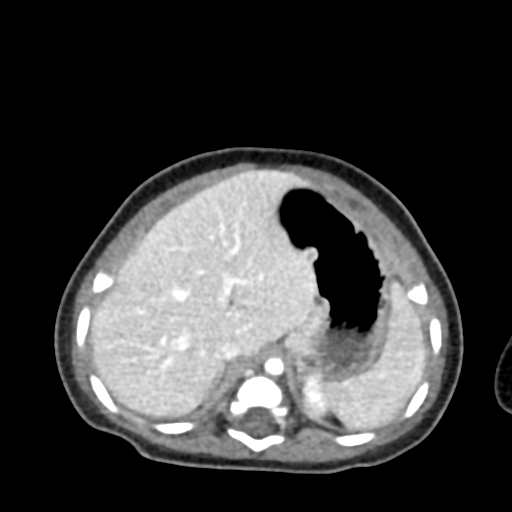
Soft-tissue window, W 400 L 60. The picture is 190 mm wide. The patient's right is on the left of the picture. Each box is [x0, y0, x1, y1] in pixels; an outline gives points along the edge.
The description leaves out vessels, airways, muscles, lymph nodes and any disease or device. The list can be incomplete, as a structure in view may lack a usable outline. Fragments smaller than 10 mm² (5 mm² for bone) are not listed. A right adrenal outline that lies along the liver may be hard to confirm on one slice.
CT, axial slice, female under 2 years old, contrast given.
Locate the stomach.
Outline 298,185 320,190 346,208 371,236 389,274 387,319 381,346 365,368 341,381 324,377 312,357 312,340 324,320 325,307 307,260 287,240 276,218 280,199 287,190.
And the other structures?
Spinal canal: [241, 407, 275, 438]
Liver: outline 251,170 281,170 296,175 302,181 281,194 274,207 273,218 285,241 307,264 314,291 311,310 295,327 262,347 233,358 224,358 198,404 190,412 180,416 159,416 126,407 109,392 94,368 89,341 94,312 124,261 167,212 194,194 230,176
Spleen: outline 393,279 401,284 419,319 425,345 425,367 417,387 396,419 376,429 348,431 334,415 324,381 344,382 375,362 386,340
Pancreas: outline 319,304 322,307 321,320 318,327 309,339 309,357 306,358 295,351 291,347 290,343 292,337 304,326 313,310
Right adrenal gland: outline 223,362 226,362 223,374 210,398 207,402 204,403 205,396
Left adrenal gland: [293, 355, 314, 387]
Left kidney: [303, 372, 330, 418]
Bones: [77, 307, 90, 346]; [90, 376, 117, 411]; [93, 272, 113, 292]; [156, 422, 192, 433]; [228, 429, 283, 451]; outline 258,376 262,376 271,380 280,390 281,399 277,406 279,408 286,409 286,412 283,415 277,417 270,408 262,405 250,406 239,414 234,414 231,411 231,404 238,400 237,395 242,385 250,378; [336, 433, 373, 445]; [405, 383, 427, 416]; [407, 284, 427, 304]; [430, 318, 441, 353]
Skin surface: outline 235,146 311,150 356,166 401,201 439,259 453,287 461,316 463,361 455,390 443,415 420,442 404,453 383,463 333,473 184,467 145,457 97,429 82,417 68,397 54,353 54,326 60,299 78,262 116,209 147,178 195,154; [494, 346, 510, 409]